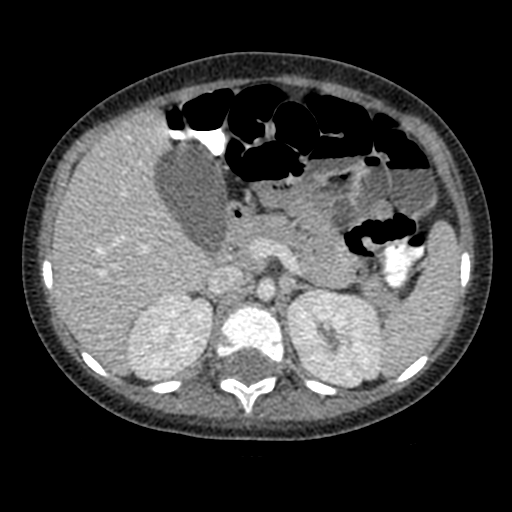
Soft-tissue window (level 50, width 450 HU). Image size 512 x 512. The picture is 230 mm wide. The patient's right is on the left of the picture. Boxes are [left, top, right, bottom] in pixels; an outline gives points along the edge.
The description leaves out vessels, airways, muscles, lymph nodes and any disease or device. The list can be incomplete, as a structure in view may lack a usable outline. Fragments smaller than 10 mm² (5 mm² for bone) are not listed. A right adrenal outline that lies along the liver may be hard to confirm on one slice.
Pediatric CT, axial slice, 3-year-old boy, with intravenous and oral contrast.
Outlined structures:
The vertebral canal is at outline 243,349 251,349 258,352 267,360 267,370 265,374 256,381 242,381 234,377 228,368 231,356. Liver: outline 152,109 161,113 169,143 168,149 153,163 153,191 190,242 207,255 210,268 202,288 162,291 136,314 124,337 127,372 123,376 109,371 91,356 57,314 53,305 53,236 62,198 87,151 118,123; area 47.9 cm². Gallbladder at outline 178,147 192,147 202,151 219,170 225,201 226,229 224,241 216,251 199,246 186,234 154,185 154,169 158,160 166,152; area 10.9 cm². Spleen: outline 441,220 453,229 457,240 459,302 447,329 432,350 416,357 396,375 385,377 381,372 382,320 415,289 429,257 430,230; area 13.5 cm². Pancreas at outline 276,214 284,215 291,222 299,239 299,246 294,248 263,234 256,235 248,246 248,253 255,266 252,269 246,268 239,260 240,229 251,222; outline 374,275 378,276 387,288 393,294 397,295 397,301 395,304 382,313 380,313 374,304 360,292 362,284 368,278; area 4.9 cm². The duodenum is at outline 232,200 237,200 244,204 249,210 250,218 246,222 241,224 237,229 236,257 232,261 218,264 215,262 214,256 223,247 227,238 227,210 228,204; area 2.2 cm². The small bowel is at outline 257,82 316,90 358,101 369,109 376,127 404,130 421,146 432,163 437,182 437,202 433,213 407,238 384,245 376,265 349,285 333,287 308,279 300,265 301,235 292,218 285,211 262,209 254,192 239,183 224,163 223,153 228,138 224,127 236,94; area 57.1 cm². The large bowel is at outline 228,86 235,89 235,94 223,124 226,138 220,156 214,157 197,140 176,140 168,136 164,117 164,112 168,108 200,92; [373, 112, 398, 127]; outline 418,233 424,237 425,252 422,258 410,269 409,277 404,285 398,290 392,290 386,283 381,269 384,248 389,245 403,243; area 10.3 cm². Right kidney at outline 171,291 183,292 193,299 201,297 211,305 211,332 203,352 188,367 163,380 142,379 134,374 130,366 127,337 139,314 156,298; area 11.8 cm². Left kidney: outline 318,289 358,296 375,310 380,324 380,368 376,380 365,379 354,387 343,387 310,374 300,364 288,329 287,308 298,294; area 15.2 cm². Bone: [43, 261, 52, 288]; [82, 352, 106, 375]; [152, 381, 180, 393]; outline 245,307 254,307 263,310 276,321 283,349 279,361 273,360 260,349 251,345 242,346 228,354 219,354 218,347 222,327 231,314; outline 229,378 237,380 246,387 249,387 252,384 257,383 266,378 275,379 274,385 271,390 264,393 260,393 253,401 251,408 248,412 246,411 241,400 234,393 226,391 221,387 222,381; [306, 380, 335, 394]; [397, 356, 427, 381]; [460, 253, 469, 285]. Body surface (skin) at outline 232,52 318,56 363,68 399,85 429,106 449,127 469,157 483,189 491,225 492,267 487,302 473,338 454,367 427,394 385,419 347,433 299,441 232,441 189,437 138,425 96,403 65,375 44,346 28,311 22,282 24,222 37,177 58,141 90,109 124,87 185,62.